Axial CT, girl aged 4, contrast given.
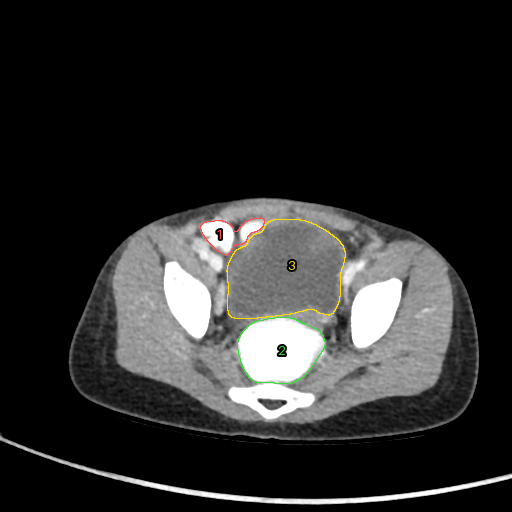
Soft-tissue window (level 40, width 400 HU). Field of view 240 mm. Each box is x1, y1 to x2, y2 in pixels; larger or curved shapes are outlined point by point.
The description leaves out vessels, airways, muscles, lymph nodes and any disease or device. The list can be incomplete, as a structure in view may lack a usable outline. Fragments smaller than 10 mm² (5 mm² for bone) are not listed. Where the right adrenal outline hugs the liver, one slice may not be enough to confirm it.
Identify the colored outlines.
1: small bowel
2: rectum
3: bladder
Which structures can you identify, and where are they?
Small bowel: outline [260, 217, 265, 220, 263, 226, 259, 230, 252, 232, 244, 243, 235, 245, 227, 255, 216, 250, 206, 240, 200, 229, 200, 225, 203, 222, 222, 220, 229, 223, 233, 227, 233, 230, 236, 231, 245, 221]; area 3.0 cm². Bladder at outline [273, 219, 311, 222, 328, 231, 343, 245, 345, 257, 340, 273, 340, 296, 333, 313, 328, 315, 307, 309, 257, 318, 234, 318, 228, 314, 228, 262, 236, 249, 244, 246, 253, 234, 260, 232]; area 21.4 cm². The rectum is at outline [274, 317, 294, 318, 316, 328, 325, 341, 323, 350, 307, 373, 291, 383, 253, 381, 245, 373, 238, 355, 237, 341, 242, 331, 254, 321]; area 10.3 cm². The uterus with cervix is at x1=293 y1=312 x2=321 y2=325. The bone is at outline [172, 261, 176, 262, 184, 271, 202, 283, 209, 293, 210, 315, 207, 328, 201, 337, 194, 337, 190, 334, 176, 319, 167, 303, 163, 283, 164, 272, 165, 265]; outline [257, 385, 288, 388, 301, 393, 310, 393, 314, 398, 313, 401, 307, 406, 297, 407, 274, 418, 266, 418, 248, 405, 234, 401, 229, 395, 229, 391, 233, 387, 247, 388] with a hole [258, 397, 285, 399, 287, 403, 276, 410, 268, 410, 257, 401]; outline [392, 278, 396, 278, 401, 282, 401, 293, 391, 323, 375, 341, 365, 347, 357, 347, 352, 340, 351, 334, 351, 308, 356, 295, 362, 288, 368, 285]. The body surface (skin) is at outline [259, 192, 306, 198, 395, 224, 423, 238, 450, 263, 471, 303, 479, 353, 473, 394, 455, 418, 415, 433, 348, 443, 297, 445, 211, 437, 144, 421, 98, 405, 78, 390, 69, 370, 72, 337, 94, 282, 115, 248, 142, 226, 173, 212, 225, 197].